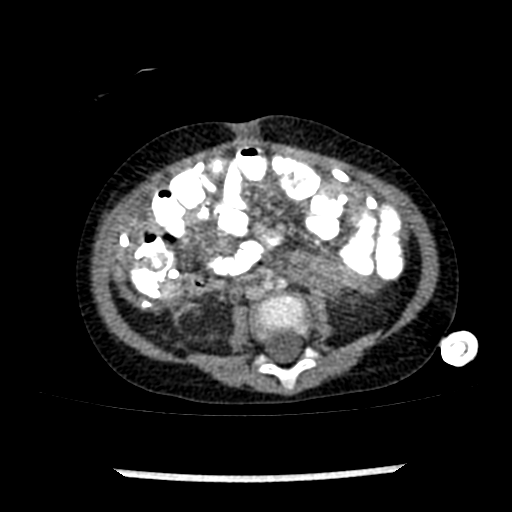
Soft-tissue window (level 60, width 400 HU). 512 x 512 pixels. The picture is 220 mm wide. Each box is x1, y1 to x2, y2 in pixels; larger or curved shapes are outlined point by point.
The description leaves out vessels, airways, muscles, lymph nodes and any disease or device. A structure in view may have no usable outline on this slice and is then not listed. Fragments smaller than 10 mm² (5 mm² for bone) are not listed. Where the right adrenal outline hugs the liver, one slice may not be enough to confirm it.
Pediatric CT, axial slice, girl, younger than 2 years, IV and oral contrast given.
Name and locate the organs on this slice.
- Vertebral canal: x1=263 y1=335 x2=300 y2=362
- Small bowel: outline [242, 144, 263, 146, 308, 164, 342, 170, 388, 201, 405, 218, 408, 227, 408, 257, 401, 278, 387, 286, 302, 247, 294, 248, 280, 265, 261, 265, 229, 278, 181, 271, 176, 251, 167, 246, 162, 229, 152, 215, 147, 202, 148, 191, 168, 173]
- Large bowel: outline [142, 202, 147, 205, 159, 227, 163, 243, 175, 253, 177, 269, 182, 273, 225, 280, 221, 289, 182, 298, 162, 313, 140, 309, 120, 295, 110, 269, 110, 249, 115, 234]; outline [296, 249, 304, 250, 318, 258, 339, 265, 377, 282, 381, 285, 381, 290, 375, 295, 366, 296, 341, 284, 305, 271, 293, 265, 289, 261, 290, 255]
- Bone: x1=256 y1=296 x2=302 y2=337; outline [307, 349, 311, 350, 316, 354, 311, 358, 315, 364, 311, 367, 300, 371, 295, 377, 291, 387, 288, 387, 287, 383, 284, 383, 277, 375, 273, 373, 262, 372, 259, 370, 261, 364, 257, 360, 260, 356, 263, 356, 264, 364, 273, 364, 282, 370, 290, 370, 306, 357]
- Body surface (skin): outline [261, 118, 295, 118, 321, 124, 384, 154, 418, 184, 443, 220, 456, 262, 455, 306, 446, 321, 433, 322, 429, 326, 429, 352, 424, 360, 399, 378, 368, 389, 315, 395, 285, 403, 203, 401, 155, 391, 127, 379, 104, 358, 93, 341, 78, 300, 76, 262, 84, 225, 104, 185, 135, 153, 162, 135, 196, 124, 241, 123]